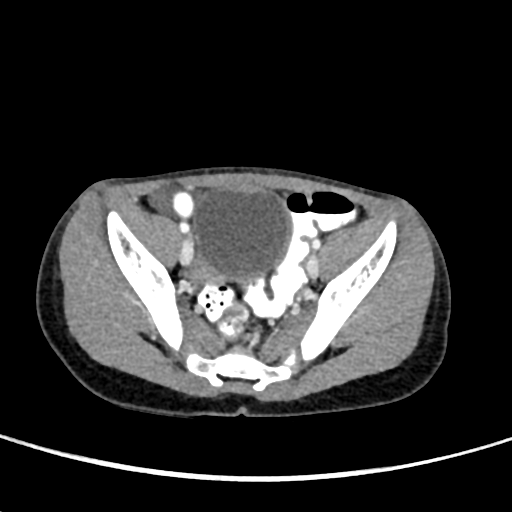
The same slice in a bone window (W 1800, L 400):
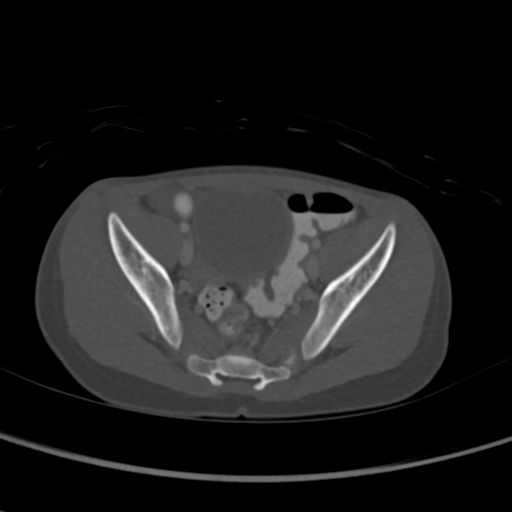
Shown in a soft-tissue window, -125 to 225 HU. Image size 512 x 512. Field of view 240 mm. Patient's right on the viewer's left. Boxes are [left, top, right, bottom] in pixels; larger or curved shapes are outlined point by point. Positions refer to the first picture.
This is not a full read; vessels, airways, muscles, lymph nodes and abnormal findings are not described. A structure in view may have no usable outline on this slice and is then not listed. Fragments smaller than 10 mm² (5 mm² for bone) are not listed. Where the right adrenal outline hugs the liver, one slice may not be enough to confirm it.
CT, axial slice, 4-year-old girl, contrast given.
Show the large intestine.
At [172, 192, 194, 218]; [196, 278, 235, 322]; outline 322,189 338,191 349,197 355,205 356,218 342,227 320,233 310,241 310,249 303,262 309,281 283,315 256,316 242,300 243,294 238,284 270,272 283,259 293,229 285,197 292,192.
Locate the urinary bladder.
Outline 228,187 267,190 282,201 289,216 289,239 280,259 269,269 251,277 220,275 202,261 198,251 195,234 197,204 208,192.
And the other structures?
Gonad (ovary): [189, 260, 210, 282]
Rectum: [217, 303, 249, 341]
Bones: outline 113,211 165,268 171,280 182,332 177,349 161,335 145,304 115,259 107,227 108,215; outline 190,354 196,354 206,360 214,360 227,354 240,354 251,357 271,368 284,366 286,364 285,361 293,354 294,362 288,367 291,371 289,377 270,382 262,390 256,390 253,387 260,381 259,378 251,379 240,376 222,375 220,373 216,373 215,375 222,382 221,385 212,385 206,377 198,375 188,368 187,359; outline 391,221 395,224 395,243 381,275 329,343 314,357 305,359 302,355 301,342 314,320 318,301 326,286 357,261
Skin surface: outline 224,165 296,170 395,195 419,212 443,254 451,297 445,353 425,385 393,403 352,411 275,418 181,418 116,407 95,396 74,378 42,332 35,298 44,249 64,212 83,191 102,180